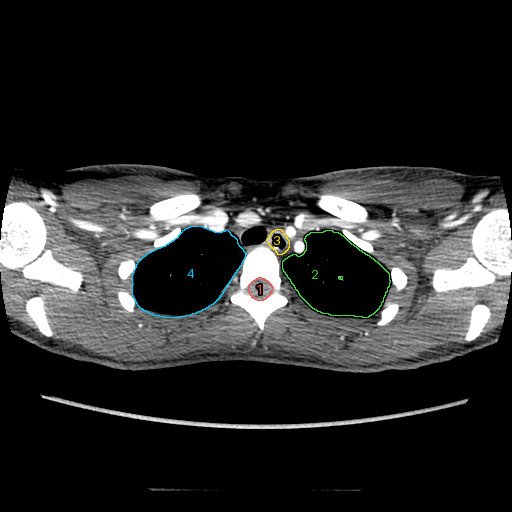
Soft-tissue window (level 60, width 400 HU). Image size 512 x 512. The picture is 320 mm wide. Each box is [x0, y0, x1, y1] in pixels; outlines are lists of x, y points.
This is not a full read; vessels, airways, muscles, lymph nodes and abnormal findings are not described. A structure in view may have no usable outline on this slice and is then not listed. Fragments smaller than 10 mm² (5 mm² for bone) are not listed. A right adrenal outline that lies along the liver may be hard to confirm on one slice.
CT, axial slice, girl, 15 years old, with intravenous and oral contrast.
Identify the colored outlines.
1: spinal canal
2: left lung
3: esophagus
4: right lung
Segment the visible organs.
Right lung at outline 190,226 202,226 215,232 228,230 246,253 241,265 221,296 201,311 163,317 143,310 132,295 132,274 137,262. Spinal canal: outline 258,277 264,278 272,286 271,293 263,300 257,300 253,298 248,291 248,285. Esophagus: outline 275,229 281,229 289,240 289,247 282,254 277,254 275,250 267,242 270,233. Left lung: outline 325,230 343,235 389,273 390,282 383,301 368,317 330,315 317,311 299,295 282,269 285,258 304,252 307,234. The skeleton is at outline 16,202 28,205 41,217 45,226 44,249 50,251 58,263 81,275 81,282 75,291 49,281 26,277 21,268 10,268 1,263 0,245 3,237 4,211 9,204; outline 32,298 40,298 43,302 45,316 51,331 49,335 46,335 39,329 26,310 26,304; [118, 260, 134, 279]; [118, 292, 133, 311]; outline 185,194 192,194 196,196 199,200 198,205 193,209 170,219 155,219 152,216 150,210 154,204 163,200 167,200; [154, 229, 179, 246]; outline 259,247 268,248 274,254 278,264 280,279 278,293 286,300 283,306 274,310 266,318 263,327 260,327 247,311 231,300 232,296 241,289 240,277 246,257 251,251 with a hole 259,277 266,279 275,289 270,296 263,300 256,300 243,290 252,280; outline 323,196 338,196 358,204 364,209 366,213 365,219 363,221 351,221 344,217 330,213 320,206 320,200; [346, 233, 371, 251]; [379, 304, 397, 325]; [392, 268, 406, 289]; outline 495,210 504,210 507,214 508,237 511,245 510,272 506,275 496,275 492,282 484,285 438,291 433,284 434,273 440,269 457,269 469,258 475,256 472,249 474,229 487,214; outline 480,304 485,306 489,310 489,317 481,331 474,338 468,339 466,335 470,325 472,310 475,306. Outer skin contour at outline 98,164 149,164 206,176 256,180 296,178 369,166 428,166 489,176 501,187 510,212 510,298 499,332 488,346 442,363 374,373 343,373 262,361 210,361 130,371 85,363 41,349 14,332 1,298 1,211 12,180 21,170 61,171.